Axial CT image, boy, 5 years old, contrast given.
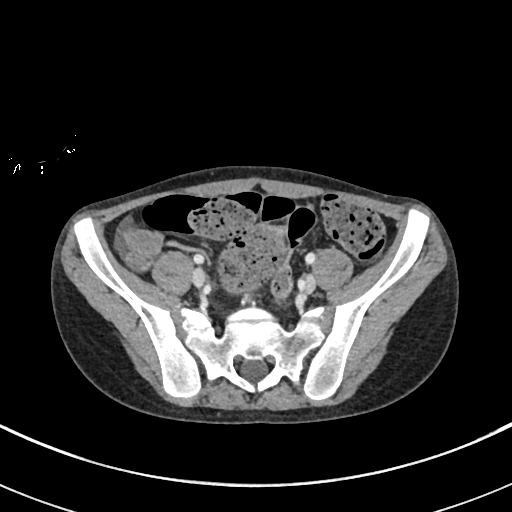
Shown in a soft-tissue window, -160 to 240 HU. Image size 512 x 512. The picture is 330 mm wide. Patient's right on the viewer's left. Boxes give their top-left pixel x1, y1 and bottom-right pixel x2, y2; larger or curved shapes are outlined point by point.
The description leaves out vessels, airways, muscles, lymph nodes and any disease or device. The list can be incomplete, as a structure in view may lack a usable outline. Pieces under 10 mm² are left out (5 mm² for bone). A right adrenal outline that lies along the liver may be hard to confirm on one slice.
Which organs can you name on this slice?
Small bowel and large bowel.
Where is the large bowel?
Outline [242, 190, 285, 196, 301, 205, 308, 198, 315, 200, 317, 218, 290, 256, 293, 286, 289, 295, 282, 299, 272, 295, 269, 281, 247, 294, 226, 290, 217, 271, 219, 256, 228, 243, 226, 240, 160, 231, 147, 226, 142, 220, 142, 208, 167, 193, 213, 196]; outline [169, 240, 175, 241, 185, 246, 201, 248, 207, 254, 211, 264, 209, 265, 205, 257, 197, 251, 189, 251, 175, 246, 167, 246, 165, 243]; outline [326, 192, 334, 192, 346, 200, 368, 206, 377, 213, 385, 227, 386, 237, 383, 249, 376, 258, 367, 262, 362, 261, 349, 253, 328, 234, 320, 211, 320, 201]; area 60.0 cm².
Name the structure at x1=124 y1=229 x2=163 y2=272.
Small bowel.
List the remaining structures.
Bone: outline [85, 218, 91, 220, 98, 241, 120, 279, 140, 299, 169, 312, 175, 335, 197, 368, 199, 389, 195, 394, 176, 397, 165, 390, 159, 358, 142, 319, 126, 299, 94, 272, 81, 251, 74, 226]; outline [184, 308, 202, 313, 218, 340, 224, 335, 229, 318, 248, 308, 266, 312, 270, 320, 287, 333, 307, 322, 318, 326, 323, 337, 301, 359, 296, 381, 283, 375, 275, 384, 262, 390, 258, 389, 258, 383, 275, 367, 275, 357, 267, 354, 261, 358, 247, 358, 236, 354, 232, 359, 233, 368, 253, 387, 254, 390, 249, 391, 223, 375, 213, 379, 208, 377, 205, 364, 186, 343, 188, 332, 183, 327, 186, 317, 181, 313]; x1=303 y1=307 x2=323 y2=317; outline [413, 209, 428, 217, 427, 229, 415, 261, 404, 274, 378, 295, 364, 312, 349, 349, 341, 381, 333, 393, 323, 399, 312, 399, 306, 394, 304, 385, 313, 359, 332, 330, 336, 307, 363, 295, 385, 273, 400, 246, 409, 212]
Body surface (skin): outline [222, 166, 276, 166, 314, 172, 377, 192, 413, 198, 433, 211, 453, 248, 459, 298, 447, 350, 423, 383, 401, 399, 360, 415, 309, 423, 229, 425, 179, 421, 136, 411, 105, 395, 83, 375, 64, 346, 52, 307, 50, 272, 62, 228, 75, 212, 93, 202, 173, 176]